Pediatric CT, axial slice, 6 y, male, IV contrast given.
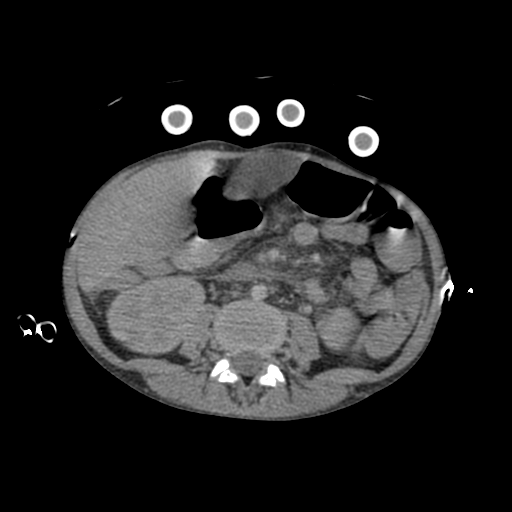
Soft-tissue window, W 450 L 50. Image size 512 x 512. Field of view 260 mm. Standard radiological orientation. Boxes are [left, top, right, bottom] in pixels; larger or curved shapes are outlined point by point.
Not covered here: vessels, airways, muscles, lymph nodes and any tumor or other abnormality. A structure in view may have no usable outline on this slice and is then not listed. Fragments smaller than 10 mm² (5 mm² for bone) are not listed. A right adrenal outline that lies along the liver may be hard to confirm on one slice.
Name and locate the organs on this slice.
| Label | Position |
|---|---|
| Liver | outline 185,156 214,158 216,161 175,207 169,239 152,256 120,267 85,292 77,278 77,262 82,238 90,223 132,176 154,164; about 22.8 cm² on this slice |
| Large intestine | outline 212,174 225,178 223,194 226,198 262,203 267,214 263,230 229,249 203,273 164,273 122,289 109,287 106,283 114,274 149,261 172,242 176,237 176,217 181,204 201,180; outline 304,158 380,185 411,217 413,229 407,233 371,234 369,226 361,221 328,222 299,212 287,199 283,188 295,176; outline 415,270 420,271 423,275 424,288 421,309 410,334 391,355 384,359 373,359 363,352 353,353 352,347 368,322 377,316 394,311 396,307 396,281; about 41.1 cm² on this slice |
| Right kidney | outline 168,277 187,278 202,286 204,298 199,313 186,335 175,346 160,353 136,351 111,333 108,310 125,290 148,280; about 14.4 cm² on this slice |
| Gallbladder | outline 257,152 276,152 295,156 298,159 297,169 290,179 262,197 234,198 228,196 225,193 225,189 234,170 245,156; about 6.4 cm² on this slice |
| Small intestine | [291, 221, 368, 245]; [296, 276, 328, 306]; [341, 255, 395, 315]; [374, 228, 421, 272]; about 15.1 cm² on this slice |
| Left kidney | [320, 307, 355, 350]; about 2.9 cm² on this slice |
| Skeleton | [211, 359, 237, 382]; [260, 364, 283, 385] |
| Outer skin contour | outline 221,138 255,153 271,141 298,140 368,173 414,202 429,220 441,243 451,278 445,286 445,302 429,343 413,366 397,380 356,403 314,417 276,421 223,417 172,407 140,393 106,370 79,341 64,310 60,266 72,227 87,201 110,177 138,160 164,149 177,150 199,140 |